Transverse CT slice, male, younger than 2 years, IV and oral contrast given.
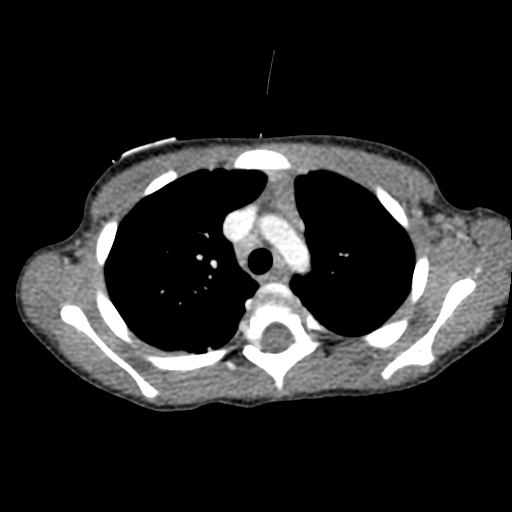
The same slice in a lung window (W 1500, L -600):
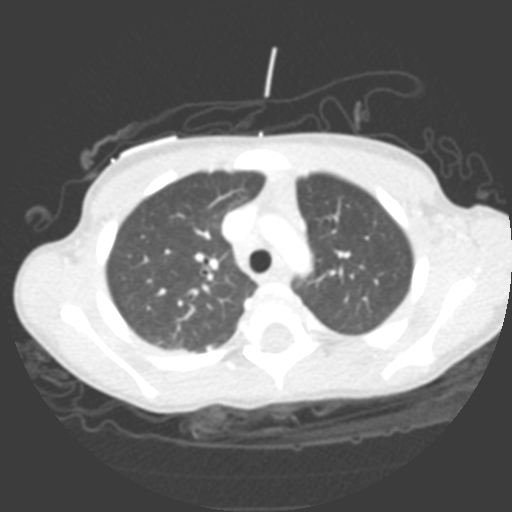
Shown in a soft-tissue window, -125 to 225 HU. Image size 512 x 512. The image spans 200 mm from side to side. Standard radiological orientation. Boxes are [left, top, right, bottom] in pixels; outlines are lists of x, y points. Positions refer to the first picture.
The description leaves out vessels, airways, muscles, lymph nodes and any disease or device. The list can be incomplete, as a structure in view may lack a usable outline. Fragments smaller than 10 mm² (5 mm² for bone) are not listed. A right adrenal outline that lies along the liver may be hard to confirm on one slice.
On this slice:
Right lung: outline 201,170 253,170 265,177 258,194 227,212 221,222 221,234 231,245 235,263 257,286 243,301 243,312 235,330 224,343 216,347 208,345 202,351 181,347 165,349 136,334 121,315 108,289 106,262 120,225 140,202 165,186
Thymus: outline 266,170 285,171 292,174 293,201 295,209 304,224 304,229 302,231 300,231 280,210 270,203 265,201 262,203 261,208 258,209 256,200 263,191 268,180 268,175 265,171
Spinal canal: [262, 323, 291, 353]
Esophagus: [268, 266, 289, 283]
Left lung: outline 316,171 336,174 367,190 403,229 413,250 413,271 405,298 380,325 361,335 344,335 329,329 302,303 290,285 295,276 304,276 312,269 306,226 298,210 295,184 299,176
Skeleton: outline 66,305 73,305 78,307 85,316 94,333 102,342 151,386 157,392 156,394 151,397 145,395 136,380 128,371 108,356 87,334 79,330 75,326 64,321 60,313 62,308; [96, 222, 116, 263]; outline 98,293 101,293 111,303 118,313 125,325 127,336 129,339 128,341 118,336 104,320 98,307; [145, 171, 175, 193]; outline 222,350 224,351 224,353 213,363 186,370 161,368 149,359 150,357 165,358 189,355 202,355 209,352; [235, 150, 289, 169]; outline 266,304 285,307 291,314 297,315 304,332 316,344 312,351 299,359 285,372 280,387 269,373 251,361 243,352 247,345 252,345 258,347 262,353 278,354 296,342 291,330 284,323 277,320 271,321 262,330 259,337 255,339 248,337 246,331 250,326 251,318 259,307; [264, 284, 289, 295]; [366, 320, 406, 347]; [377, 189, 407, 225]; outline 466,278 472,280 475,283 475,286 460,301 436,331 430,347 433,357 432,360 423,365 418,363 406,364 397,368 387,378 385,378 382,375 382,372 388,365 430,330 440,313 449,289 456,282; [412, 258, 428, 301]
Outer skin contour: outline 293,134 343,135 393,146 420,161 454,202 491,210 510,219 511,280 507,300 510,308 486,341 433,378 394,393 249,407 209,405 163,411 126,401 88,383 62,364 28,329 16,301 16,287 23,266 35,252 62,238 75,226 91,188 120,156 136,147 164,139